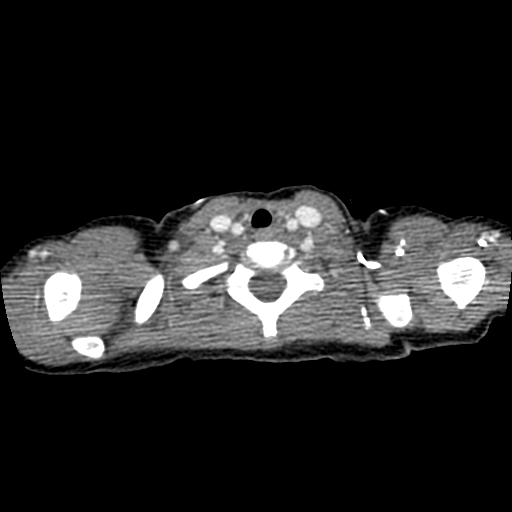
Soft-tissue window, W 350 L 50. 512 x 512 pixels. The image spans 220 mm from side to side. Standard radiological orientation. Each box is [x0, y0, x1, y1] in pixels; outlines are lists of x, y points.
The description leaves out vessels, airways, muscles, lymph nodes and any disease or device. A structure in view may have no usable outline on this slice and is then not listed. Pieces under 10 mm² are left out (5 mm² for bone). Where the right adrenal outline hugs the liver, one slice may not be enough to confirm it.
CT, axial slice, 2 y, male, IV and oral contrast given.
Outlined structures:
Spinal canal: [249, 271, 284, 301]. Esophagus: [254, 216, 284, 240]. Skeleton: [44, 272, 81, 320]; [72, 337, 103, 357]; outline 158,275 161,276 163,280 163,288 159,301 148,318 142,322 138,322 136,320 136,308 139,298 146,284; [183, 263, 226, 288]; outline 295,263 303,272 317,274 322,280 323,286 321,289 309,289 303,292 277,316 275,335 266,336 264,335 262,321 258,315 230,295 227,280 240,264 253,272 247,282 248,291 261,302 274,302 287,287 287,280 283,271; [247, 242, 286, 267]; [379, 294, 411, 326]; [437, 257, 485, 308]. Outer skin contour at outline 293,185 325,190 357,212 414,205 449,215 487,217 510,226 510,303 487,331 472,342 378,362 196,360 130,372 58,375 37,371 22,357 1,305 4,300 1,264 27,243 105,216 158,215 215,194 267,191.